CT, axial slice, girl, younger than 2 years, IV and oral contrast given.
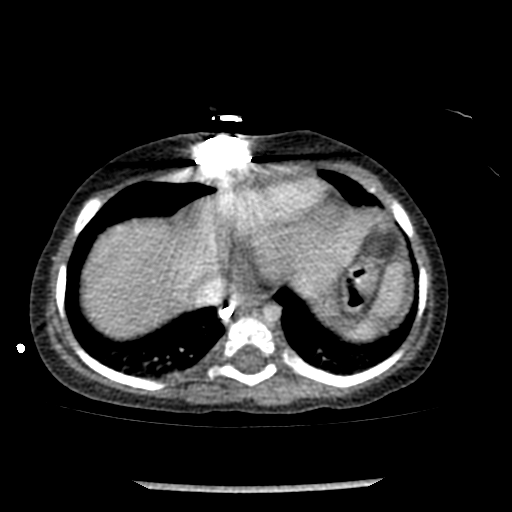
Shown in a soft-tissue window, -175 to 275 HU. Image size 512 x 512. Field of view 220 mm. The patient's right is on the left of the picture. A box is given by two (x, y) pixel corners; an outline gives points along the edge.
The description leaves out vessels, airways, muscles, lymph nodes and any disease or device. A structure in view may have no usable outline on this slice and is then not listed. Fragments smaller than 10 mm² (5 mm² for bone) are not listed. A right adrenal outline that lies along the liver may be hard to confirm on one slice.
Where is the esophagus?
At (218, 295)-(240, 323).
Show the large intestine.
At (339, 238)-(386, 315).
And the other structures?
Right lung: outline (140, 182) (195, 183) (206, 186) (209, 191) (170, 214) (132, 216) (107, 225) (95, 235) (79, 269) (77, 308) (85, 324) (115, 346) (92, 353) (91, 345) (80, 341) (76, 336) (68, 317) (68, 264) (80, 233) (88, 223) (110, 199); outline (205, 308) (213, 311) (223, 328) (223, 332) (194, 362) (179, 364) (169, 354) (148, 356) (144, 351) (139, 354) (134, 352) (131, 346) (133, 343) (150, 336) (189, 313)
Liver: outline (205, 197) (213, 198) (214, 210) (227, 234) (228, 251) (223, 268) (203, 281) (183, 311) (137, 335) (118, 339) (98, 330) (89, 319) (81, 297) (84, 262) (96, 241) (116, 224) (137, 218) (168, 218); outline (364, 207) (378, 208) (381, 219) (362, 237) (356, 253) (343, 271) (318, 295) (312, 299) (306, 299) (288, 281) (294, 258) (300, 252) (324, 243) (332, 235) (341, 216) (347, 210)
Heart: outline (291, 176) (308, 176) (327, 182) (343, 196) (348, 208) (323, 242) (303, 249) (293, 257) (283, 281) (268, 284) (260, 279) (230, 234) (215, 209) (215, 201) (218, 194) (227, 188)
Spinal canal: (232, 344)-(266, 375)
Left lung: outline (280, 292) (292, 294) (302, 300) (318, 322) (349, 344) (362, 345) (374, 342) (396, 329) (410, 313) (412, 319) (404, 339) (385, 358) (349, 371) (333, 370) (309, 363) (289, 344) (282, 328) (283, 307) (276, 299); outline (321, 170) (330, 170) (347, 176) (358, 183) (369, 194) (372, 195) (375, 198) (376, 203) (372, 205) (352, 204) (332, 184) (325, 180) (319, 174)
Stomach: (312, 282)-(338, 322)
Spleen: outline (397, 257) (403, 260) (407, 273) (407, 288) (400, 307) (393, 317) (370, 338) (357, 339) (349, 336) (348, 333) (361, 322) (372, 309) (378, 297) (386, 270) (390, 262)
Skeleton: (56, 266)-(65, 315); (74, 199)-(100, 233); outline (78, 350) (81, 350) (98, 363) (116, 372) (127, 376) (161, 384) (162, 386) (158, 389) (149, 390) (134, 387) (110, 379) (87, 364) (77, 352); outline (269, 364) (274, 365) (275, 371) (269, 377) (253, 385) (249, 385) (235, 378) (221, 373) (217, 373) (216, 369) (214, 370) (214, 374) (211, 377) (209, 375) (209, 371) (211, 369) (221, 368) (226, 365) (231, 366) (242, 374) (253, 375) (262, 371); (225, 318)-(273, 356); outline (400, 352) (401, 354) (399, 357) (389, 367) (379, 374) (362, 382) (346, 387) (330, 385) (300, 374) (284, 361) (283, 356) (284, 353) (286, 353) (289, 358) (297, 357) (307, 366) (335, 376) (352, 376) (367, 371); (392, 202)-(412, 236); (419, 268)-(426, 314)
Outer skin contour: outline (213, 131) (250, 134) (308, 131) (322, 134) (370, 157) (405, 189) (435, 237) (448, 288) (445, 324) (438, 347) (428, 366) (416, 379) (376, 401) (349, 409) (292, 415) (181, 414) (96, 401) (71, 390) (51, 373) (32, 343) (30, 292) (38, 260) (71, 197) (94, 172) (129, 150) (177, 135)